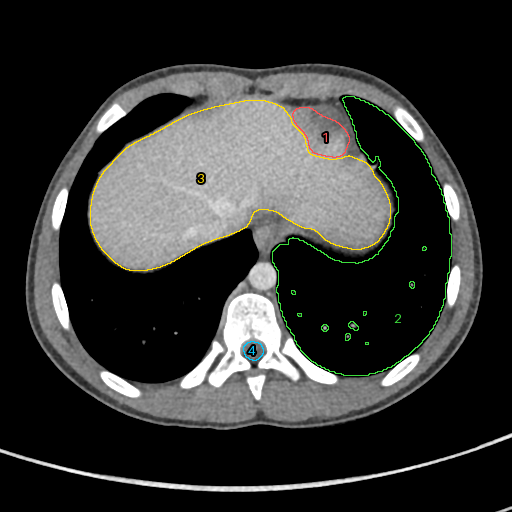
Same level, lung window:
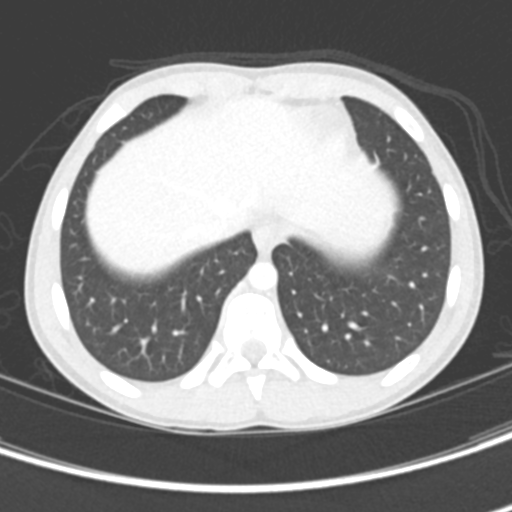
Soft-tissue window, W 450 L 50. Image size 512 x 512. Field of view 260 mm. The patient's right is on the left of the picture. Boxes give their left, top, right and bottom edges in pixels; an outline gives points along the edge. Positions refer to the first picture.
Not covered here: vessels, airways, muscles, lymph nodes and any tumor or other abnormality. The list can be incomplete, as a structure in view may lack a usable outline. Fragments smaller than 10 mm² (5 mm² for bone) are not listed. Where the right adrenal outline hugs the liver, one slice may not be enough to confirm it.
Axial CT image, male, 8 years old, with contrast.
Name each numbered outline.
1: heart
2: left lung
3: liver
4: spinal canal
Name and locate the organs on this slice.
Right lung: outline (159, 94) (183, 96) (188, 103) (162, 123) (125, 141) (95, 172) (85, 202) (85, 224) (95, 251) (119, 272) (132, 277) (155, 276) (187, 256) (247, 230) (257, 256) (225, 298) (215, 332) (199, 360) (188, 371) (172, 379) (141, 381) (111, 371) (82, 344) (72, 324) (62, 288) (60, 230) (74, 181) (96, 141) (139, 104); 57.2 cm²
Liver: outline (244, 100) (265, 100) (283, 107) (303, 134) (311, 154) (329, 159) (349, 155) (370, 166) (390, 203) (389, 223) (379, 240) (361, 249) (342, 247) (275, 211) (259, 209) (253, 213) (246, 227) (206, 242) (160, 267) (129, 270) (115, 263) (99, 246) (90, 225) (92, 194) (103, 171) (126, 147) (172, 122) (203, 109); 83.4 cm²
Spinal canal: left=243, top=341, right=263, bottom=360
Esophagus: left=253, top=216, right=276, bottom=246; 1.5 cm²
Left lung: outline (345, 96) (364, 100) (388, 114) (421, 149) (441, 189) (451, 234) (445, 298) (433, 328) (400, 361) (368, 375) (343, 375) (329, 371) (300, 350) (280, 310) (276, 292) (278, 271) (272, 262) (272, 251) (279, 244) (287, 244) (292, 237) (303, 240) (335, 260) (361, 262) (378, 253) (394, 226) (394, 216) (398, 211) (396, 192) (379, 169) (378, 157) (372, 162) (360, 148) (342, 100); 65.7 cm²
Heart: left=292, top=107, right=349, bottom=157; 4.8 cm²
Bones: left=52, top=189, right=67, bottom=228; left=52, top=284, right=68, bottom=328; outline (114, 104) (117, 104) (125, 113) (106, 128) (99, 131) (97, 129) (99, 121); outline (102, 372) (108, 372) (121, 378) (137, 389) (139, 395) (136, 397) (130, 397) (111, 388) (102, 379); outline (215, 341) (221, 346) (222, 351) (214, 357) (206, 370) (201, 382) (189, 388) (182, 387) (181, 383) (183, 379) (209, 354) (212, 350) (213, 343); outline (247, 293) (262, 296) (272, 304) (280, 330) (279, 352) (282, 352) (290, 338) (307, 360) (336, 378) (333, 383) (313, 380) (285, 353) (282, 355) (298, 374) (296, 379) (278, 369) (259, 367) (259, 362) (267, 353) (265, 344) (259, 339) (246, 340) (240, 346) (241, 356) (250, 365) (248, 369) (234, 371) (219, 386) (210, 383) (210, 375) (228, 350) (224, 340) (228, 306) (233, 299); left=247, top=375, right=264, bottom=399; outline (413, 355) (417, 355) (419, 358) (417, 363) (410, 371) (390, 385) (382, 384) (384, 378) (399, 363); outline (398, 108) (404, 110) (419, 126) (422, 133) (421, 139) (417, 139) (411, 135) (397, 119) (395, 112); left=444, top=185, right=459, bottom=219; left=447, top=266, right=460, bottom=305
Skin surface: outline (198, 63) (246, 68) (317, 63) (366, 72) (392, 86) (413, 105) (455, 165) (471, 203) (481, 249) (482, 281) (475, 317) (462, 343) (444, 366) (416, 390) (382, 411) (348, 423) (310, 429) (267, 425) (235, 429) (152, 425) (128, 417) (85, 392) (58, 369) (38, 342) (27, 313) (26, 268) (36, 218) (55, 172) (94, 114) (117, 89) (154, 70)